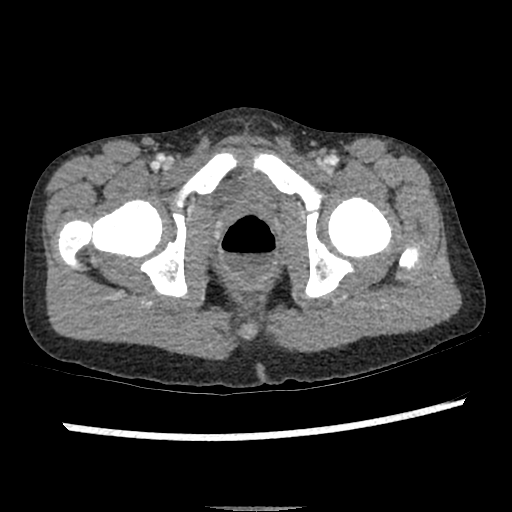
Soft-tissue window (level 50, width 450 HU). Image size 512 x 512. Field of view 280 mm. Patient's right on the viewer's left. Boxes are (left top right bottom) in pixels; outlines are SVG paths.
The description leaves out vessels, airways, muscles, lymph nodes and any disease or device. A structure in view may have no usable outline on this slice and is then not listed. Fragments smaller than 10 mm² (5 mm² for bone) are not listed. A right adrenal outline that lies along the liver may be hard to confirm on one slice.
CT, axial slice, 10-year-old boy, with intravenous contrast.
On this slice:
| Structure | Location |
|---|---|
| Urinary bladder | outline M251 178H257L269 188L271 196L269 202L266 205L261 207H252L242 202L240 198L241 188L245 182Z |
| Rectum | outline M243 211L258 212L269 220L279 248V264L273 278L263 289L253 292L242 291L229 280L219 256L220 235L225 222L231 216Z |
| Right proximal femur | outline M131 200L148 202L161 215L162 235L151 250L143 255L131 257L102 251L89 242L75 255L80 265H71L62 258L58 239L66 222L94 221Z |
| Left proximal femur | outline M354 197L367 200L376 206L391 228L390 241L386 248L379 253L368 256H347L336 250L330 242L326 230V220L331 209L337 203Z; outline M408 245L415 246L418 255L416 262L411 267L405 268L400 266L399 259L402 252Z |
| Other bones | outline M175 213L184 217L186 228L183 269L187 290L182 296L178 297L160 293L155 288L149 276L140 269L145 261L161 253L169 242H173L176 239L177 226L173 216Z; outline M221 153L231 154L236 161L235 165L224 174L213 190L205 194H201L195 190L189 192L183 198L182 205L180 207L177 204V201L183 187L215 155Z; outline M260 154H271L280 159L321 195L319 206L315 210L318 213L317 238L330 253L348 261L353 269L326 294L310 297L305 291L310 269L305 232L306 217L311 212L306 209L305 202L298 193L289 194L280 191L264 172L254 167V159Z |
| Skin surface | outline M242 107L274 112L320 130L389 136L425 154L447 184L482 281L484 308L476 327L425 353L360 375L247 388L187 387L126 379L66 363L46 353L28 329L22 299L26 218L32 193L44 170L63 153L88 142L112 136L172 130L218 112Z |